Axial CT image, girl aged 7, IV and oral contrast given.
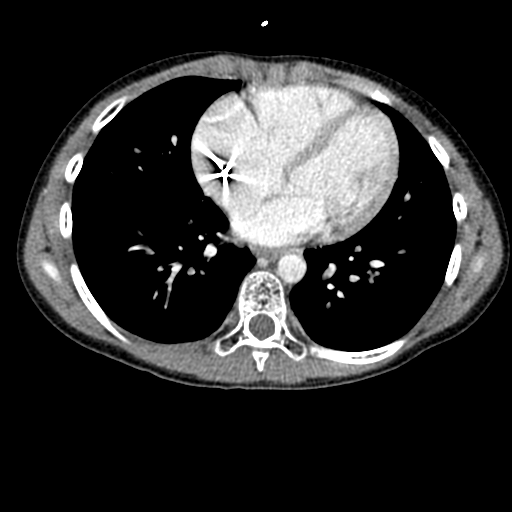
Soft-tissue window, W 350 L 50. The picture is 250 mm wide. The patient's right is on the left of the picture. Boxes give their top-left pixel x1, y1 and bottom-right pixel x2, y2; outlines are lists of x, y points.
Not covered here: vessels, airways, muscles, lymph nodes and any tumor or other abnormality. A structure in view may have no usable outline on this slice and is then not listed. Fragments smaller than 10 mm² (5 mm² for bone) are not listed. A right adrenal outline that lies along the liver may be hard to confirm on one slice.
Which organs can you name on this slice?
Spinal canal, right lung, left lung, heart and esophagus.
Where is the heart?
Outline [270, 84, 340, 88, 374, 105, 388, 119, 397, 145, 395, 179, 378, 210, 352, 234, 313, 245, 254, 241, 237, 231, 232, 220, 199, 183, 192, 165, 191, 145, 196, 128, 207, 110, 216, 100, 234, 90].
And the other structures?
- Spinal canal: x1=249 y1=314 x2=274 y2=337
- Right lung: outline [187, 75, 234, 79, 241, 83, 238, 89, 218, 97, 201, 115, 191, 136, 190, 159, 202, 191, 227, 218, 228, 227, 221, 239, 246, 247, 254, 256, 255, 263, 243, 278, 231, 309, 215, 331, 195, 341, 168, 344, 147, 340, 124, 329, 105, 313, 93, 296, 73, 251, 71, 196, 84, 158, 100, 130, 142, 93] with a hole [210, 243, 217, 251, 208, 257, 204, 249]
- Left lung: outline [384, 105, 398, 112, 415, 128, 441, 165, 455, 218, 453, 247, 437, 293, 410, 329, 398, 338, 371, 349, 335, 349, 316, 342, 308, 335, 292, 309, 290, 292, 308, 269, 304, 257, 306, 250, 336, 244, 356, 234, 377, 215, 390, 196, 398, 178, 400, 148, 394, 125, 382, 109] with a hole [371, 259, 384, 262, 380, 273, 371, 282, 367, 274] with a hole [330, 262, 336, 265, 336, 272, 323, 280, 321, 274]
- Esophagus: x1=254 y1=245 x2=272 y2=265
- Skeleton: x1=59 y1=204 x2=71 y2=235; x1=65 y1=154 x2=81 y2=181; outline [73, 266, 77, 268, 89, 292, 103, 312, 110, 325, 120, 335, 120, 337, 104, 326, 88, 309, 82, 300, 72, 278, 71, 269]; x1=92 y1=99 x2=123 y2=130; outline [254, 272, 267, 272, 279, 282, 285, 305, 283, 321, 288, 332, 295, 339, 303, 342, 307, 348, 307, 352, 301, 360, 296, 360, 280, 347, 255, 347, 245, 343, 223, 355, 216, 351, 218, 342, 222, 338, 229, 337, 240, 321, 240, 293, 245, 287, 246, 280] with a hole [261, 310, 273, 319, 275, 331, 268, 338, 260, 341, 250, 333, 248, 323, 250, 318]; x1=253 y1=351 x2=267 y2=370; outline [395, 342, 400, 342, 401, 344, 392, 354, 377, 361, 363, 364, 338, 362, 328, 357, 319, 356, 316, 354, 312, 355, 310, 353, 310, 350, 312, 349, 324, 353, 330, 351, 365, 352, 387, 346]; x1=370 y1=90 x2=387 y2=101; x1=430 y1=137 x2=449 y2=165; x1=446 y1=246 x2=461 y2=283; x1=453 y1=194 x2=466 y2=219
- Outer skin contour: outline [201, 51, 338, 59, 385, 74, 437, 108, 481, 164, 510, 223, 510, 275, 479, 318, 458, 335, 391, 371, 344, 385, 301, 390, 218, 389, 176, 383, 87, 349, 53, 326, 26, 291, 16, 258, 22, 214, 41, 164, 71, 118, 105, 86, 152, 62]